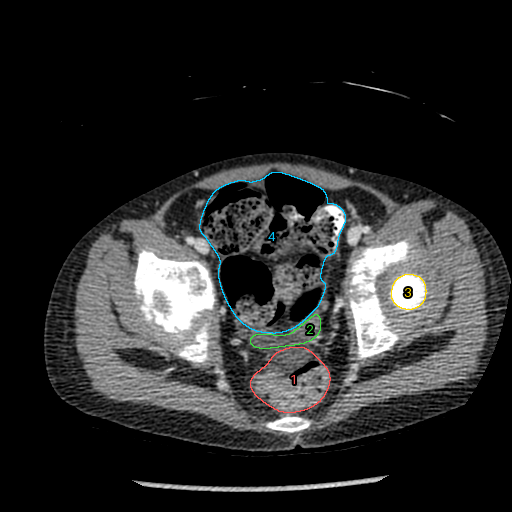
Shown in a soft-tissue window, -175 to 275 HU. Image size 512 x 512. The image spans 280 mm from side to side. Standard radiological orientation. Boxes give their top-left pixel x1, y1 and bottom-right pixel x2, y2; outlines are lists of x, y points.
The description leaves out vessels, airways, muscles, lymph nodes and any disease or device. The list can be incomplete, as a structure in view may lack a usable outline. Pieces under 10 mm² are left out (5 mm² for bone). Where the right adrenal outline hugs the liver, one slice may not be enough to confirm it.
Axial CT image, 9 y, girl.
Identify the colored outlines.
1: rectum
2: uterus with cervix
3: head of the left femur
4: large bowel
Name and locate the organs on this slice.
Large bowel: outline [271, 172, 289, 174, 320, 187, 327, 202, 336, 204, 345, 214, 336, 249, 323, 262, 320, 277, 325, 289, 318, 306, 295, 327, 275, 333, 251, 329, 235, 316, 220, 286, 219, 258, 199, 229, 203, 210, 216, 189, 237, 180, 259, 180]
Rectum: outline [289, 347, 304, 347, 311, 351, 327, 368, 330, 377, 328, 388, 320, 401, 307, 409, 295, 412, 274, 409, 258, 398, 250, 387, 253, 375, 276, 352]
Uterus with cervix: outline [314, 314, 317, 314, 320, 318, 320, 330, 318, 334, 309, 341, 294, 345, 270, 348, 259, 348, 253, 346, 250, 343, 250, 338, 255, 334, 288, 334]
Head of the left femur: x1=391 y1=274 x2=426 y2=309
Remaining bones: outline [142, 251, 152, 252, 160, 259, 198, 262, 209, 271, 213, 304, 210, 309, 197, 311, 198, 315, 190, 320, 188, 329, 169, 332, 156, 323, 153, 314, 150, 319, 146, 318, 141, 309, 144, 297, 136, 292, 134, 283]; outline [203, 328, 205, 328, 205, 332, 207, 335, 207, 345, 204, 351, 206, 357, 202, 361, 194, 361, 180, 355, 180, 352, 187, 350, 192, 344, 199, 343, 196, 340, 196, 335, 199, 334]; x1=267 y1=417 x2=309 y2=431; outline [402, 241, 408, 246, 405, 258, 385, 266, 373, 284, 375, 288, 373, 293, 378, 300, 381, 314, 384, 316, 382, 322, 387, 330, 397, 336, 397, 339, 388, 349, 360, 357, 350, 303, 352, 300, 358, 303, 360, 298, 368, 299, 373, 293, 368, 291, 366, 295, 359, 292, 358, 284, 351, 282, 350, 268, 355, 259, 360, 257, 366, 249, 394, 245]
Body surface (skin): outline [259, 153, 316, 156, 408, 180, 459, 204, 486, 227, 510, 267, 510, 298, 485, 368, 471, 393, 459, 406, 402, 429, 344, 444, 253, 453, 197, 445, 128, 429, 82, 413, 56, 392, 46, 369, 44, 326, 54, 283, 77, 242, 112, 211, 173, 178, 208, 164]